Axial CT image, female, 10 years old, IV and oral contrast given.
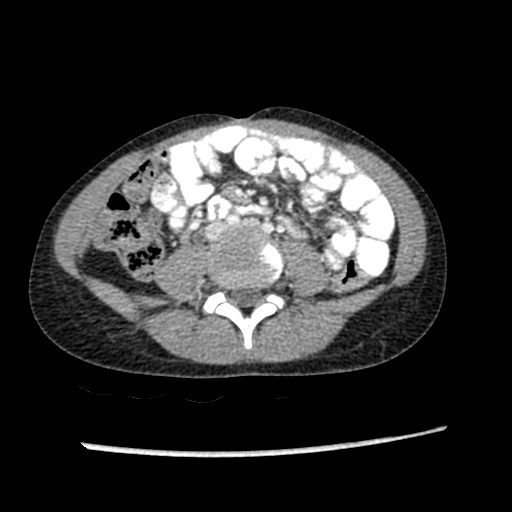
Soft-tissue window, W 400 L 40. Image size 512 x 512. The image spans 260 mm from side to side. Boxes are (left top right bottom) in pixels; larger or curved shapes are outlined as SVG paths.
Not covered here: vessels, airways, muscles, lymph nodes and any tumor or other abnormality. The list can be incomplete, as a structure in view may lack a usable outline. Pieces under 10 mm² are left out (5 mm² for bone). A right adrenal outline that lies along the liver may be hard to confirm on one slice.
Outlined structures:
[{"structure": "large intestine", "location": ["outline M152 158L156 174L147 193L148 204L161 220L159 234L165 257L152 279L140 281L125 269L113 251L96 249L91 244V232L94 220L107 197L120 189L122 181L139 163Z", "(331 258 367 293)"]},
{"structure": "small intestine", "location": ["outline M234 125L329 144L350 158L377 184L394 216L393 230L386 241L389 258L381 273L370 276L351 254L338 269L331 270L326 266L324 249L334 232L328 224L338 218L351 223L360 218L357 211L342 207L338 190L329 192L327 201L322 205L307 209L300 193L287 180L270 170L261 173L245 170L235 161L232 150L218 153L223 172L207 176L205 181L213 183L219 192L226 186L240 189L253 202L270 207L276 215L296 222L307 237L293 238L274 215L232 212L221 219H207L205 201L189 210L179 229L170 227L168 216L150 200L161 153L168 146Z"]},
{"structure": "bones", "location": ["outline M217 293L223 294L225 300L233 306L245 320L249 319L257 308L266 303L269 296L273 295L280 298L282 300V304L274 312L263 317L254 326L251 332V346L248 348L244 345V336L241 329L234 321L227 316L219 314L215 311L210 313L205 310L204 305L208 298Z", "(262 245 281 267)"]},
{"structure": "skin surface", "location": ["outline M272 107L310 111L351 128L393 156L424 189L439 217L446 252L443 299L424 335L392 359L360 370L304 376L223 378H179L117 371L83 361L51 341L34 317L28 285L38 237L48 214L63 193L117 148L162 124L195 114L243 116Z"]}]